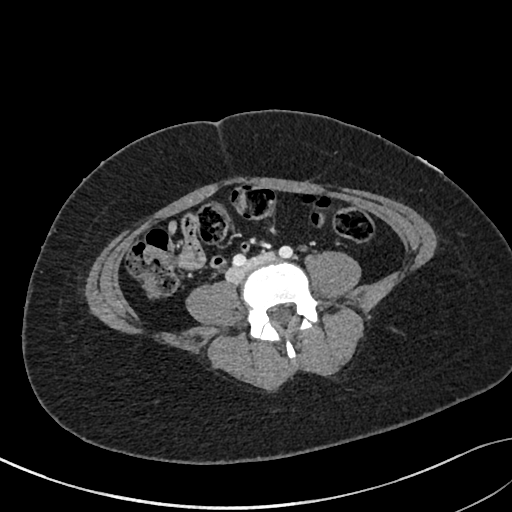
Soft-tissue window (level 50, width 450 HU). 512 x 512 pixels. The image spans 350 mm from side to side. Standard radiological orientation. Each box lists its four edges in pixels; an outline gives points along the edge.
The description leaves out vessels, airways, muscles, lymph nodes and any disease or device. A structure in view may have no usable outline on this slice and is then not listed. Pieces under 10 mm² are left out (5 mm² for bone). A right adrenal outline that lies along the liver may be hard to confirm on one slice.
CT, axial slice, 10-year-old female, contrast given.
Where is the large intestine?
Outline (156, 227) (165, 230) (171, 238) (174, 270) (179, 285) (172, 295) (163, 299) (152, 300) (147, 297) (140, 283) (127, 271) (124, 261) (130, 247) (148, 231); outline (210, 201) (219, 202) (227, 209) (230, 218) (230, 224) (223, 241) (220, 243) (207, 245) (201, 241) (198, 234) (196, 224) (196, 210); outline (237, 184) (253, 184) (272, 188) (276, 193) (276, 206) (273, 215) (269, 219) (263, 220) (244, 219) (230, 201) (230, 193) (233, 187); outline (304, 193) (320, 194) (328, 196) (332, 199) (330, 207) (325, 210) (322, 214) (321, 225) (318, 229) (314, 228) (309, 222) (309, 206) (301, 201) (301, 196); outline (346, 206) (362, 208) (372, 218) (375, 224) (375, 231) (368, 240) (358, 243) (351, 239) (343, 237) (334, 231) (332, 227) (334, 213) (338, 208).
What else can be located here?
- Small intestine: outline (186, 212) (190, 212) (193, 214) (194, 229) (197, 240) (206, 258) (206, 262) (202, 267) (192, 270) (181, 269) (176, 266) (176, 254) (183, 247) (184, 244) (184, 238) (180, 229) (180, 219) (182, 215); left=210, top=254, right=226, bottom=267; left=239, top=241, right=249, bottom=253
- Bones: outline (271, 264) (290, 264) (302, 272) (307, 281) (309, 294) (316, 302) (317, 318) (310, 322) (310, 327) (301, 329) (305, 317) (297, 312) (294, 302) (272, 305) (265, 312) (278, 339) (264, 340) (251, 334) (248, 317) (252, 308) (244, 299) (243, 294) (249, 276) (256, 270); left=286, top=342, right=295, bottom=357
- Skin surface: outline (255, 110) (309, 112) (372, 132) (427, 161) (471, 198) (510, 243) (511, 373) (479, 395) (425, 419) (347, 443) (278, 459) (192, 467) (142, 461) (93, 447) (62, 427) (45, 410) (34, 393) (24, 364) (24, 306) (30, 278) (46, 236) (77, 186) (118, 150) (163, 128) (186, 122) (219, 120)